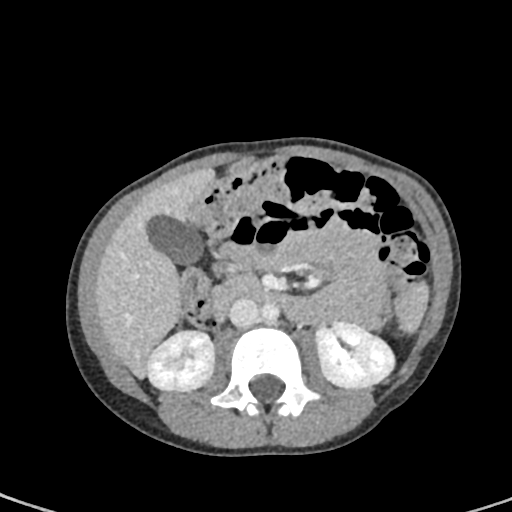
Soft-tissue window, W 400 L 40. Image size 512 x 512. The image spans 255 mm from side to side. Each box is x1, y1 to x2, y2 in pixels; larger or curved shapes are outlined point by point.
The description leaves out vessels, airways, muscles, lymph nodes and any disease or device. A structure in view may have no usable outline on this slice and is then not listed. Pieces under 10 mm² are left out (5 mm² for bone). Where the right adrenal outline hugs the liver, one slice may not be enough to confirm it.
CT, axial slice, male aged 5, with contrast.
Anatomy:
| Organ or tissue | Where |
|---|---|
| Liver | outline [203, 169, 213, 172, 213, 180, 191, 204, 183, 219, 157, 212, 147, 218, 143, 227, 148, 244, 175, 270, 179, 309, 173, 325, 149, 350, 144, 374, 138, 377, 115, 353, 102, 327, 96, 299, 100, 263, 113, 234, 143, 198, 169, 182]; x1=227 y1=156 x2=255 y2=173 |
| Gallbladder | x1=145 y1=215 x2=203 y2=263 |
| Spleen | x1=393 y1=282 x2=428 y2=335 |
| Pancreas | x1=224 y1=273 x2=261 y2=290 |
| Duodenum | outline [218, 285, 232, 292, 257, 291, 264, 293, 287, 294, 291, 298, 291, 304, 289, 307, 284, 308, 278, 303, 257, 303, 250, 299, 241, 299, 233, 301, 229, 310, 225, 314, 220, 314, 213, 308, 211, 293, 212, 289] |
| Small intestine | outline [262, 201, 283, 204, 293, 212, 318, 213, 334, 206, 343, 210, 360, 208, 378, 214, 375, 255, 385, 270, 386, 288, 380, 306, 383, 317, 380, 329, 370, 329, 348, 319, 337, 319, 326, 325, 310, 325, 290, 319, 286, 313, 294, 304, 294, 296, 306, 296, 324, 284, 319, 270, 309, 261, 290, 263, 273, 274, 239, 271, 234, 260, 225, 261, 220, 257, 218, 250, 223, 240, 233, 232, 240, 219, 255, 212] |
| Large intestine | x1=176 y1=267 x2=219 y2=333; outline [282, 155, 318, 158, 378, 175, 387, 180, 405, 201, 415, 218, 416, 230, 427, 243, 430, 260, 426, 272, 419, 279, 393, 293, 392, 319, 384, 315, 382, 308, 388, 291, 388, 271, 378, 252, 381, 215, 377, 211, 336, 204, 318, 211, 293, 210, 283, 202, 266, 198, 258, 203, 256, 209, 241, 215, 233, 229, 221, 237, 204, 233, 188, 219, 194, 203, 217, 180, 259, 160] |
| Right kidney | outline [186, 330, 200, 331, 209, 336, 215, 356, 211, 377, 206, 383, 191, 391, 159, 389, 148, 377, 148, 358, 165, 341, 178, 332] |
| Left kidney | outline [341, 321, 355, 324, 376, 335, 391, 350, 394, 358, 393, 367, 379, 382, 366, 387, 343, 388, 331, 383, 322, 374, 316, 332, 320, 328] |
| Skeleton | outline [259, 329, 279, 330, 289, 337, 297, 351, 303, 385, 318, 396, 309, 399, 295, 416, 291, 412, 287, 415, 279, 413, 285, 403, 278, 400, 286, 385, 272, 373, 256, 374, 247, 383, 256, 400, 253, 405, 257, 413, 251, 415, 245, 408, 240, 410, 211, 402, 230, 382, 232, 356, 239, 339, 245, 333] |
| Outer skin contour | outline [278, 138, 320, 138, 355, 146, 405, 166, 429, 182, 447, 209, 459, 248, 461, 280, 453, 325, 439, 357, 420, 386, 372, 429, 345, 445, 300, 455, 218, 456, 181, 449, 154, 439, 123, 421, 97, 398, 82, 377, 72, 354, 66, 327, 66, 291, 74, 254, 95, 214, 110, 198, 138, 178, 204, 146] |